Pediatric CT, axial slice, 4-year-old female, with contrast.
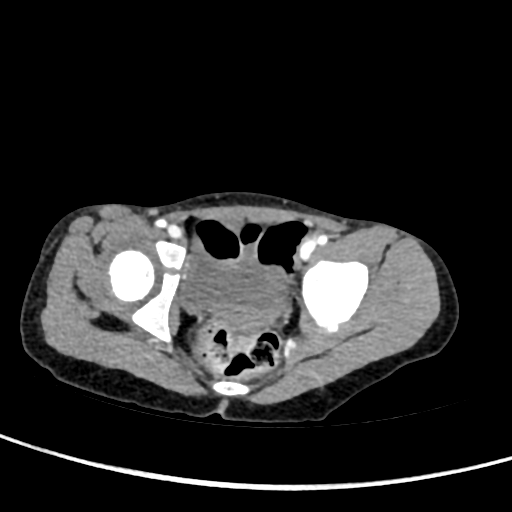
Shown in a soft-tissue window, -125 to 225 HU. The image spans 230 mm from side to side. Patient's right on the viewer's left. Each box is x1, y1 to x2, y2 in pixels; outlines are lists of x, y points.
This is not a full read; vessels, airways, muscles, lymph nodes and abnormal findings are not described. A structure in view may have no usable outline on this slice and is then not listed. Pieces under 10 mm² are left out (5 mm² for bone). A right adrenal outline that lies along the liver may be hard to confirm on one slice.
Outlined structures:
Right femoral head: outline [130, 249, 137, 250, 146, 255, 151, 261, 154, 270, 154, 278, 150, 290, 142, 298, 134, 301, 122, 300, 115, 295, 112, 289, 109, 273, 110, 264, 114, 257, 120, 252]
Urinary bladder: outline [194, 257, 204, 257, 219, 263, 250, 257, 261, 266, 281, 270, 286, 278, 284, 309, 279, 314, 258, 310, 200, 313, 187, 309, 181, 300, 181, 289, 190, 261]
Small intestine: outline [205, 218, 248, 219, 261, 222, 264, 226, 255, 241, 252, 254, 236, 259, 217, 260, 196, 251, 191, 243, 194, 223]
Rectum: outline [218, 321, 245, 332, 261, 328, 276, 331, 281, 344, 276, 367, 266, 375, 245, 380, 224, 379, 210, 373, 198, 357, 196, 336, 204, 325]
Uterus and cervix: outline [236, 312, 258, 312, 267, 314, 273, 317, 274, 320, 267, 325, 261, 325, 251, 329, 241, 329, 236, 327, 224, 318, 225, 315]
Large intestine: outline [289, 219, 300, 220, 309, 229, 298, 248, 301, 268, 295, 292, 292, 295, 287, 290, 288, 277, 286, 272, 282, 268, 263, 264, 255, 257, 256, 245, 265, 228, 276, 222]
Other bones: outline [166, 273, 170, 275, 179, 275, 179, 279, 167, 314, 167, 326, 170, 337, 168, 341, 160, 339, 138, 325, 132, 319, 132, 316, 139, 309, 161, 292, 164, 274]; outline [160, 241, 175, 244, 184, 248, 185, 254, 181, 266, 178, 269, 175, 267, 167, 267, 162, 263, 156, 249, 156, 244]; x1=214 y1=381 x2=247 y2=394; outline [322, 260, 339, 263, 355, 261, 367, 268, 367, 287, 358, 306, 347, 320, 337, 325, 335, 331, 329, 331, 317, 323, 303, 296, 305, 274]
Skin surface: outline [217, 192, 270, 194, 327, 212, 384, 223, 421, 239, 441, 258, 455, 288, 457, 321, 450, 338, 436, 353, 365, 389, 326, 417, 303, 423, 247, 423, 155, 411, 72, 387, 31, 358, 20, 331, 22, 303, 42, 246, 62, 218, 79, 208, 95, 204, 158, 205]